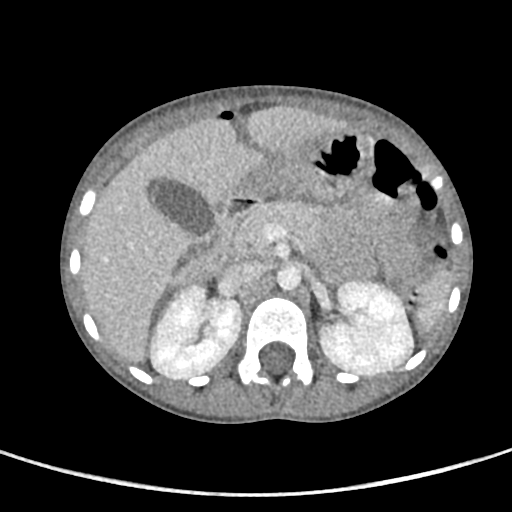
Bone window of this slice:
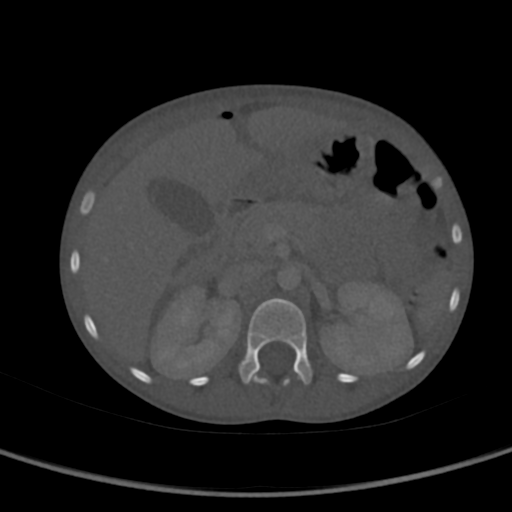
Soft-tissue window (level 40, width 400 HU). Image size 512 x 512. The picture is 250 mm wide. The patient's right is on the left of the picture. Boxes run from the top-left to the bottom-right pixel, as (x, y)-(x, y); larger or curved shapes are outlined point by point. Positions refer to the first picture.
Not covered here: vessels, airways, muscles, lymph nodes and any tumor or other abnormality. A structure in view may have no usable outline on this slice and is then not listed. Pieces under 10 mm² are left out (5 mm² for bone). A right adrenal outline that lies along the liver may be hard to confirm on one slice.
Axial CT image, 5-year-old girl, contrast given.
Structures:
Liver: outline (212, 120) (227, 122) (239, 143) (260, 152) (264, 158) (214, 202) (197, 186) (178, 175) (155, 173) (145, 181) (144, 195) (150, 208) (184, 233) (189, 241) (157, 297) (142, 358) (137, 361) (127, 359) (108, 341) (86, 297) (82, 254) (88, 222) (103, 191) (137, 156) (176, 130); outline (272, 106) (298, 108) (340, 120) (346, 126) (294, 146) (268, 149) (259, 145) (252, 138) (249, 130) (249, 117) (254, 112)
Gallbladder: outline (159, 175) (179, 178) (191, 184) (209, 200) (216, 216) (214, 232) (206, 237) (196, 237) (177, 227) (153, 208) (146, 194) (146, 184) (151, 178)
Right kidney: outline (192, 285) (205, 289) (206, 300) (217, 296) (236, 302) (241, 311) (240, 327) (230, 349) (213, 367) (193, 377) (173, 379) (154, 367) (150, 355) (151, 342) (168, 302) (179, 290)
Duodenum: outline (235, 194) (259, 195) (263, 201) (256, 209) (242, 219) (235, 232) (227, 258) (221, 270) (206, 283) (194, 282) (188, 277) (188, 265) (210, 250) (216, 243) (226, 203)
Stomach: outline (352, 127) (362, 137) (365, 160) (363, 175) (354, 187) (339, 198) (324, 201) (303, 190) (266, 194) (232, 190) (271, 153)
Pancreas: outline (284, 201) (302, 202) (311, 208) (317, 219) (319, 230) (315, 244) (310, 249) (297, 249) (292, 244) (289, 232) (279, 222) (269, 221) (262, 225) (265, 239) (264, 247) (252, 253) (239, 252) (235, 247) (235, 240) (243, 221) (266, 203)
Spinal canal: (259, 342)-(293, 374)
Small intestine: outline (361, 184) (394, 203) (403, 199) (403, 185) (408, 184) (415, 193) (420, 211) (429, 222) (431, 239) (421, 253) (417, 275) (403, 299) (391, 286) (372, 279) (353, 278) (337, 285) (331, 284) (305, 257) (320, 239) (321, 212)
Left kidney: outline (351, 281) (386, 286) (401, 303) (411, 330) (413, 349) (401, 364) (389, 371) (379, 374) (352, 373) (334, 364) (322, 349) (319, 337) (322, 326) (350, 321) (337, 302) (337, 291) (341, 285)
Large intestine: outline (380, 137) (387, 138) (397, 145) (419, 168) (434, 188) (438, 196) (438, 202) (437, 209) (431, 214) (421, 210) (416, 192) (413, 186) (407, 182) (401, 184) (399, 200) (393, 200) (366, 183) (367, 161) (373, 155) (375, 140); outline (437, 238) (441, 239) (448, 246) (449, 264) (446, 267) (439, 267) (435, 269) (421, 282) (417, 290) (417, 309) (413, 315) (410, 315) (407, 310) (408, 293) (420, 274) (422, 258) (425, 251)
Spleen: (414, 270)-(450, 334)
Skeleton: (70, 250)-(80, 273); (80, 191)-(95, 214); (84, 314)-(98, 339); (130, 367)-(152, 383); (189, 375)-(208, 386); outline (272, 298) (282, 298) (292, 302) (303, 314) (307, 359) (312, 372) (307, 384) (293, 370) (296, 358) (294, 349) (278, 339) (264, 344) (258, 351) (260, 368) (256, 374) (260, 378) (265, 378) (266, 383) (253, 380) (244, 383) (240, 376) (238, 367) (246, 353) (251, 317) (262, 302); (337, 372)-(358, 382); (405, 350)-(425, 369); (432, 177)-(441, 188); (448, 288)-(459, 311); (451, 223)-(462, 243)
Outer skin contour: outline (246, 85) (290, 85) (330, 90) (360, 98) (391, 112) (415, 130) (433, 151) (463, 206) (471, 236) (473, 262) (469, 295) (459, 326) (442, 357) (421, 381) (366, 413) (325, 422) (272, 419) (247, 423) (211, 423) (170, 413) (114, 379) (89, 352) (68, 313) (60, 277) (62, 231) (74, 190) (98, 150) (121, 127) (156, 106) (197, 92)